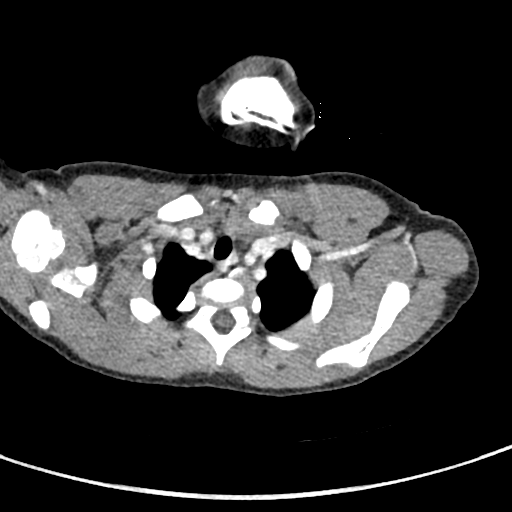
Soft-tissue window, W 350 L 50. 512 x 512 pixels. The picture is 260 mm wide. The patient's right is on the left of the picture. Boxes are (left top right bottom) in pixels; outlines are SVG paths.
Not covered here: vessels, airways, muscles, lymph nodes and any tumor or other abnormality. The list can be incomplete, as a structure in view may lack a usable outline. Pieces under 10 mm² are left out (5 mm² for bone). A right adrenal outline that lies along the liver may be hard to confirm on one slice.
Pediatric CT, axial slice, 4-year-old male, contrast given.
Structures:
[{"structure": "spinal canal", "location": ["outline M223 309L228 310L231 313L235 322L231 331L225 335L216 333L212 326L213 314Z"]},
{"structure": "right lung", "location": ["outline M171 244L177 245L186 256L207 263L209 268L187 286L182 299L173 307L175 315L168 317L156 302L155 282L156 273L164 258V252Z"], "area": "5.5 cm²"},
{"structure": "left lung", "location": ["outline M279 252H285L290 255L305 280L310 292V298L307 308L298 317L276 329H271L262 319V298L258 292V287L269 275L268 262Z"], "area": "7.1 cm²"},
{"structure": "esophagus", "location": ["outline M233 252H235L240 258L243 265V269L238 275L227 276L222 274L217 269L216 264L225 261Z"], "area": "1.1 cm²"},
{"structure": "bones", "location": ["outline M33 210L40 211L46 215L51 227L61 231V236L64 241L62 251L54 258L51 257L43 269L39 271H30L21 266L18 263L17 255L12 249V238L17 223L24 214Z", "outline M35 301H42L46 305L49 314V324L46 328H43L38 325L30 313L29 307Z", "outline M91 265L95 266V278L90 285L86 286L83 289L79 297L55 286L51 282L52 278L55 275L65 270L73 271L77 267H87Z", "outline M134 298H143L148 301L159 311L158 315L148 322H143L139 320L132 313L130 306L131 300Z", "(143 258 155 278)", "outline M184 195H191L201 206L202 212L200 214L175 221L164 220L158 217V211L161 207Z", "(178 292 195 310)", "outline M204 305H209L216 308L209 321L214 330L221 335L228 334L236 324V320L231 312L232 308L242 306L247 312V326L250 329V332L227 350L220 364L216 362V352L212 345L199 332L187 325L188 322L196 315L199 309Z", "outline M228 277L239 283L243 289V292L236 299L227 302H220L202 295L203 288L208 282Z", "outline M254 77H269L277 81L293 106L292 127L283 123L281 125L283 131H281L256 121L243 120L240 123H227L222 118V100L228 90L239 80Z", "outline M263 200H269L277 208L278 214L275 217L272 224L256 223L249 217L250 211L253 208L257 207Z", "(252 297 260 312)", "(268 337 297 350)", "(292 240 310 269)", "outline M327 283H329L332 288L331 304L327 313L318 322H314L312 320V306L314 298L318 289L323 284Z", "outline M394 281L407 286L409 300L397 313L389 328L374 344L366 362L359 367L347 362H334L319 367L316 361L322 354L338 346L358 340L371 331L376 320L381 299L388 285Z"]},
{"structure": "skin surface", "location": ["outline M1 159L25 169L114 161L181 172L302 174L342 171L360 174L455 222L466 234L475 253L477 281L473 292L454 317L417 352L390 369L341 389L269 396L116 379L72 363L1 314Z", "outline M258 54L284 60L299 78L313 105L311 129L293 147L259 149L232 143L210 130L198 113V93L210 78L220 75L234 62Z"]}]